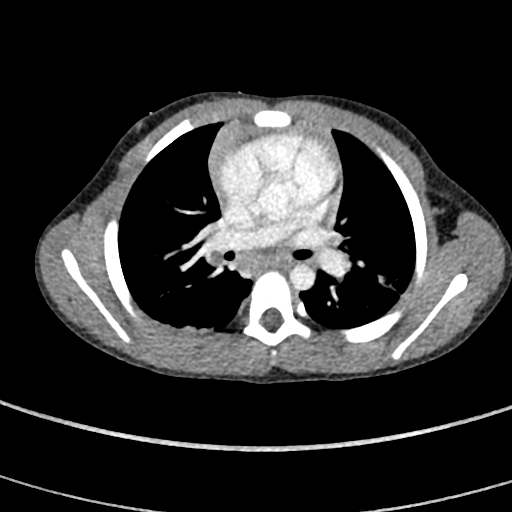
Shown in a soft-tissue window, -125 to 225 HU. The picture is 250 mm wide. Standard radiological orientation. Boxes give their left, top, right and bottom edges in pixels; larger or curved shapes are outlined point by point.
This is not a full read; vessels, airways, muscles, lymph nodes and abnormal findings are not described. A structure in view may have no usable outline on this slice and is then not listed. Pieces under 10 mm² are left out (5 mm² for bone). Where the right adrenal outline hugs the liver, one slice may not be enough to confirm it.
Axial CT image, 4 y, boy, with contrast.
Outlined structures:
Spinal canal: left=261, top=308, right=281, bottom=330. Right lung at outline (211, 124) (218, 127) (205, 158) (205, 169) (219, 214) (200, 227) (194, 224) (196, 231) (193, 236) (174, 249) (151, 253) (148, 257) (160, 258) (163, 264) (176, 254) (194, 248) (189, 257) (173, 265) (180, 274) (203, 261) (211, 270) (200, 282) (233, 272) (242, 280) (249, 281) (249, 290) (239, 300) (231, 318) (220, 327) (215, 322) (197, 325) (189, 321) (176, 325) (151, 315) (132, 294) (120, 258) (120, 221) (126, 201) (145, 168) (181, 136) with a hole (202, 192) (208, 199) (210, 213) (207, 216) (185, 216) (173, 212) (163, 200) (166, 195) (179, 207) (201, 209) with a hole (143, 217) (163, 220) (173, 225) (165, 226) (145, 222). Left lung: outline (335, 132) (347, 134) (361, 143) (389, 173) (401, 193) (413, 233) (413, 267) (406, 285) (399, 289) (397, 276) (390, 278) (380, 271) (374, 273) (373, 283) (394, 292) (397, 297) (380, 315) (358, 325) (321, 323) (308, 312) (301, 297) (302, 293) (316, 287) (320, 276) (325, 276) (332, 281) (326, 287) (328, 297) (325, 306) (333, 306) (338, 312) (341, 302) (338, 291) (346, 277) (356, 267) (360, 270) (368, 267) (368, 263) (350, 248) (357, 234) (343, 233) (339, 229) (352, 214) (338, 217) (344, 194) (344, 164). The heart is at outline (275, 131) (305, 134) (330, 150) (339, 180) (337, 208) (330, 223) (304, 243) (292, 247) (252, 247) (238, 238) (230, 223) (220, 194) (219, 168) (224, 157) (234, 148). Thymus at outline (234, 119) (236, 119) (239, 122) (238, 135) (235, 144) (223, 155) (219, 161) (216, 175) (216, 191) (210, 175) (208, 159) (214, 140) (219, 130) (225, 124). Esophagus: left=258, top=258, right=290, bottom=270. The skeleton is at outline (65, 249) (71, 253) (77, 264) (80, 275) (97, 296) (106, 310) (126, 334) (128, 341) (124, 340) (118, 334) (98, 307) (72, 277) (62, 257) (62, 252); outline (111, 222) (115, 222) (116, 224) (116, 239) (119, 264) (128, 292) (128, 303) (133, 314) (125, 307) (118, 297) (110, 281) (106, 268) (104, 255) (104, 234) (108, 225); outline (184, 120) (187, 120) (192, 126) (192, 128) (176, 137) (147, 160) (146, 159) (148, 154) (152, 148) (168, 132); outline (269, 272) (276, 272) (285, 280) (289, 290) (292, 315) (309, 330) (309, 334) (306, 337) (293, 333) (272, 345) (264, 343) (244, 332) (250, 323) (250, 305) (256, 282) (260, 277) with a hole (272, 306) (281, 312) (284, 319) (283, 324) (274, 334) (267, 332) (258, 323) (262, 312); left=254, top=110, right=289, bottom=126; outline (396, 312) (399, 314) (399, 316) (392, 325) (381, 335) (365, 342) (353, 342) (347, 338) (345, 333) (346, 331) (374, 322); outline (382, 152) (391, 159) (402, 171) (415, 192) (422, 211) (426, 234) (426, 256) (423, 271) (420, 277) (418, 276) (417, 271) (416, 237) (412, 216) (404, 194) (385, 162) (381, 154); outline (458, 274) (465, 275) (467, 278) (466, 286) (460, 292) (449, 299) (439, 309) (423, 330) (403, 350) (399, 357) (395, 358) (392, 354) (399, 345) (406, 340) (422, 324) (442, 298) (451, 281). Outer skin contour: outline (213, 91) (267, 96) (336, 96) (367, 104) (397, 119) (413, 133) (436, 163) (490, 213) (510, 238) (510, 291) (467, 339) (440, 357) (398, 373) (348, 381) (256, 385) (174, 378) (128, 364) (80, 338) (57, 317) (40, 291) (35, 273) (35, 253) (43, 231) (136, 122) (176, 100).